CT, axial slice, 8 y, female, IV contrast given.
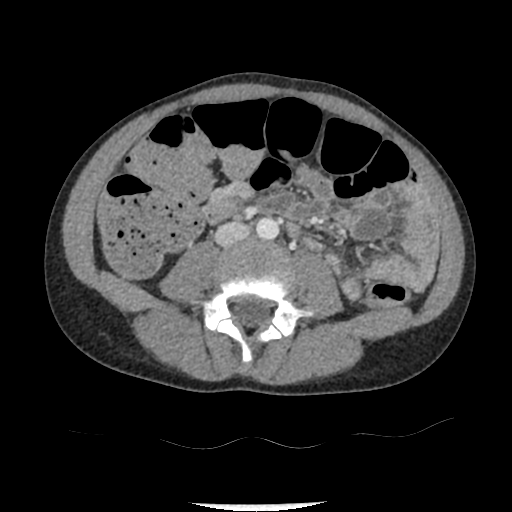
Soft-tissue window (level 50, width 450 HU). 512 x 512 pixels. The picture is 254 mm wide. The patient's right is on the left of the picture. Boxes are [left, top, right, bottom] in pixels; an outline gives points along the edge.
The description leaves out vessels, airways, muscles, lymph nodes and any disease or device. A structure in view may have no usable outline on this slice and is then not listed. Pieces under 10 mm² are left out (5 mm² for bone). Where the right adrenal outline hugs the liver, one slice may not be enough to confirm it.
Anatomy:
Large intestine: outline 284,94 293,94 317,105 325,119 337,115 378,130 382,140 365,166 353,173 330,175 318,165 315,151 309,157 292,163 285,163 266,151 246,180 233,181 224,174 222,162 217,157 210,164 215,179 213,188 199,205 206,227 197,240 180,252 168,253 149,279 129,280 117,274 102,252 97,205 107,179 126,170 123,158 136,141 161,117 174,112 189,114 195,104 264,97 271,101; [363, 281, 412, 309]
Small intestine: outline 386,137 392,138 411,161 433,201 439,221 440,252 435,275 422,293 401,282 367,279 360,299 352,302 344,295 328,263 318,253 287,235 283,227 285,217 259,212 249,203 230,218 210,226 201,208 216,187 230,182 246,182 267,156 286,165 305,160 330,177 350,175 360,172 370,162 with a hole 312,215 330,218 344,226 350,234 349,241 371,242 389,236 401,247 376,257 362,268 351,269 335,250 294,223
Bones: outline 271,278 282,285 285,292 282,298 300,311 302,315 295,320 289,334 285,336 282,334 279,338 263,340 260,338 260,334 273,324 272,319 279,304 273,299 255,293 229,296 225,301 230,314 228,318 237,328 251,356 248,361 244,361 242,344 237,339 227,333 207,327 205,305 223,292 223,285 232,281 244,280 247,283 252,280 268,280
Skin surface: outline 245,72 325,82 359,96 424,146 459,193 471,225 475,249 471,296 448,346 435,361 413,377 387,387 346,393 276,395 251,391 191,391 111,369 77,348 59,326 46,291 45,242 54,203 75,163 97,138 132,112 207,80